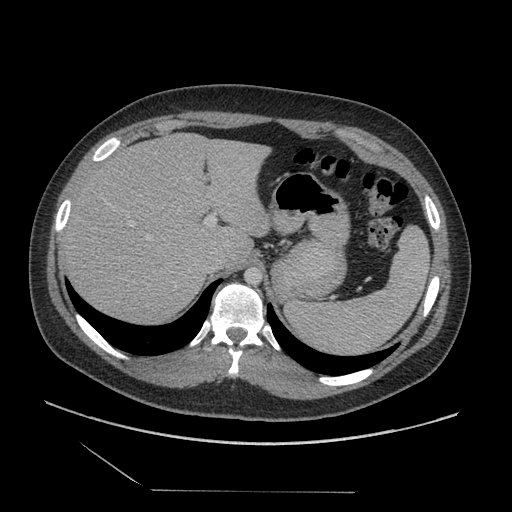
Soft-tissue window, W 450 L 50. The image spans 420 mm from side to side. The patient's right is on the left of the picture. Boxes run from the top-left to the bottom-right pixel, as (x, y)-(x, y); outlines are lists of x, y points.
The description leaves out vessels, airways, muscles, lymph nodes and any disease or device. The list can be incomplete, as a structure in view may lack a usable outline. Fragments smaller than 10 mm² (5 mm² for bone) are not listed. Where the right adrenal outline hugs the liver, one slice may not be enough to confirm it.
Axial CT image, 15-year-old boy, IV and oral contrast given.
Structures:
The spinal canal is at (227, 325)-(247, 341). The right lung is at outline (212, 283) (216, 285) (211, 294) (207, 314) (199, 330) (184, 345) (156, 355) (131, 353) (112, 344) (79, 313) (69, 293) (69, 288) (71, 288) (93, 309) (120, 322) (135, 326) (163, 326) (181, 318). Left lung: outline (269, 309) (273, 311) (277, 319) (296, 340) (316, 352) (330, 356) (365, 356) (388, 349) (391, 351) (380, 361) (356, 371) (336, 375) (320, 373) (309, 369) (297, 361) (278, 342) (268, 320). Liver: outline (173, 133) (271, 147) (259, 166) (254, 188) (269, 226) (266, 231) (251, 235) (252, 247) (239, 264) (211, 275) (175, 315) (156, 323) (125, 321) (93, 306) (72, 285) (64, 266) (63, 232) (76, 191) (89, 173) (128, 146). The spleen is at outline (409, 224) (416, 225) (426, 238) (429, 268) (419, 300) (398, 330) (375, 349) (351, 355) (328, 353) (301, 340) (286, 318) (283, 305) (292, 301) (343, 302) (380, 290) (388, 283) (399, 238). Stomach: outline (295, 171) (314, 175) (347, 204) (350, 234) (346, 247) (346, 275) (337, 288) (319, 299) (287, 299) (279, 304) (270, 281) (270, 267) (297, 242) (312, 234) (305, 220) (288, 235) (280, 235) (272, 225) (269, 207) (272, 192) (286, 175). The large intestine is at outline (304, 146) (310, 146) (314, 148) (319, 154) (330, 153) (336, 156) (345, 156) (352, 164) (352, 171) (350, 177) (346, 181) (341, 181) (331, 174) (326, 175) (317, 168) (292, 163) (291, 160) (293, 155) (296, 151); outline (364, 170) (372, 170) (380, 176) (387, 177) (393, 181) (401, 180) (412, 189) (411, 197) (394, 209) (395, 212) (403, 215) (403, 225) (393, 239) (391, 246) (381, 252) (370, 248) (366, 244) (366, 225) (369, 218) (370, 198) (360, 190) (357, 182). Bones: (56, 201)-(69, 229); outline (78, 316) (81, 317) (115, 351) (122, 356) (110, 353) (91, 339) (80, 326) (77, 319); outline (113, 138) (118, 141) (118, 145) (105, 158) (96, 160) (94, 158) (94, 154) (97, 149) (102, 144); outline (231, 284) (246, 286) (257, 294) (261, 301) (263, 325) (269, 328) (278, 346) (277, 348) (261, 329) (256, 334) (261, 342) (259, 345) (254, 343) (241, 344) (248, 333) (239, 326) (231, 326) (226, 330) (226, 335) (231, 341) (230, 344) (224, 341) (213, 343) (212, 339) (215, 334) (211, 326) (196, 344) (192, 344) (204, 324) (211, 320) (216, 296) (223, 288); outline (231, 349) (235, 352) (238, 351) (241, 353) (237, 361) (237, 371) (235, 373) (231, 373) (229, 371) (233, 361) (232, 355) (229, 351); outline (363, 370) (369, 370) (370, 373) (363, 379) (354, 383) (343, 385) (329, 385) (321, 380) (322, 378) (335, 378); outline (436, 277) (439, 281) (437, 294) (429, 310) (426, 313) (424, 313) (424, 301) (428, 287) (432, 279); (426, 198)-(439, 228). Skin surface: outline (203, 84) (250, 84) (353, 100) (392, 115) (422, 140) (455, 199) (471, 259) (469, 292) (459, 330) (444, 359) (426, 378) (380, 403) (340, 417) (304, 423) (207, 419) (168, 413) (127, 399) (76, 371) (50, 349) (34, 316) (28, 282) (32, 226) (50, 179) (76, 143) (119, 109) (157, 92).